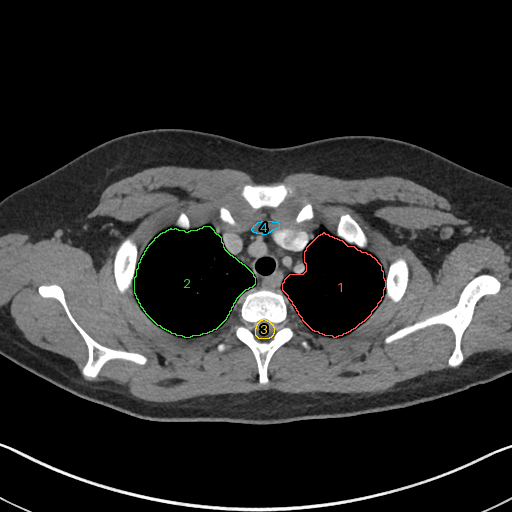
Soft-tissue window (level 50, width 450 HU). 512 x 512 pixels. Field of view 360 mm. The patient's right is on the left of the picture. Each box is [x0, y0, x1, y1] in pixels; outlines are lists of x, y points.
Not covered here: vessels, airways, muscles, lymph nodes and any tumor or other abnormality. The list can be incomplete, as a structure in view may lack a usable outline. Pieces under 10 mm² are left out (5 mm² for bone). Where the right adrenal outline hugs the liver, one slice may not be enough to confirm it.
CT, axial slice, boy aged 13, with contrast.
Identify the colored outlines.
1: left lung
2: right lung
3: spinal canal
4: thymus
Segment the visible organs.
- Right lung: outline 203,226 210,226 221,237 224,248 253,273 255,284 236,299 226,319 216,329 184,337 157,325 145,313 134,293 134,277 144,251 160,233 170,228 187,232
- Thymus: [251, 221, 279, 234]
- Spinal canal: [255, 319, 274, 338]
- Esophagus: [262, 269, 282, 289]
- Left lung: outline 323,232 374,257 381,265 385,280 383,296 371,314 355,328 336,337 312,330 282,290 282,283 289,274 302,274 306,270 304,251
- Bones: outline 50,285 56,285 61,288 64,295 65,304 70,315 74,321 96,343 111,350 139,354 145,359 145,361 143,363 138,363 125,358 110,358 103,363 93,377 86,375 83,370 89,358 89,351 86,341 68,316 61,302 54,297 42,296 38,290 41,286; [114, 241, 136, 291]; [179, 214, 188, 225]; [221, 208, 233, 223]; outline 240,327 247,329 259,344 270,343 274,339 275,335 281,329 284,328 288,328 292,333 291,337 272,354 267,365 267,381 265,382 260,381 260,373 254,353 251,348 238,337 236,333 238,328; [242, 291, 285, 322]; [243, 186, 286, 208]; [297, 205, 312, 221]; [338, 215, 365, 245]; outline 484,275 495,278 500,286 494,294 484,294 476,301 470,322 461,335 459,348 462,359 460,362 455,365 449,363 456,348 456,337 452,328 445,323 426,325 389,342 386,341 387,338 400,330 453,309 458,304 465,287 475,278; [387, 260, 407, 301]
- Skin surface: outline 164,128 205,132 263,148 284,148 343,136 390,138 424,148 510,186 511,373 430,401 347,417 270,424 233,423 228,420 154,421 75,395 2,357 0,201 105,142 135,132